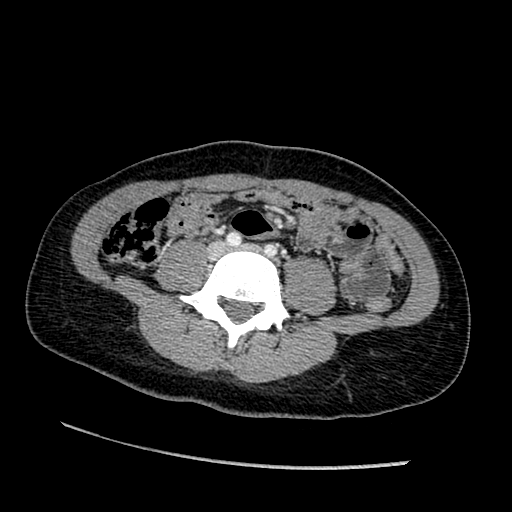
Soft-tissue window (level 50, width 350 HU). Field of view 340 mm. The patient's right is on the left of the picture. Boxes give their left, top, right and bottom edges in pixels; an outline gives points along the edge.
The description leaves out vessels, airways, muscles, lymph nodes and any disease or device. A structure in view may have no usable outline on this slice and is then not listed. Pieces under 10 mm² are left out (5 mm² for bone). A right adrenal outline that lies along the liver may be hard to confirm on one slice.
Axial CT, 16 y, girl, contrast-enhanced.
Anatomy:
Small intestine at outline (190, 192) (226, 193) (227, 199) (219, 204) (219, 211) (224, 218) (240, 209) (257, 207) (267, 215) (277, 235) (272, 238) (251, 239) (230, 230) (208, 243) (202, 243) (187, 237) (168, 234) (163, 226) (173, 201) (178, 196); outline (313, 215) (330, 217) (345, 225) (362, 223) (371, 229) (373, 235) (371, 246) (383, 258) (389, 274) (389, 284) (385, 293) (367, 298) (348, 298) (342, 289) (343, 260) (317, 247) (305, 250) (298, 248) (298, 222) (303, 216). The large intestine is at outline (155, 196) (165, 196) (170, 202) (159, 233) (158, 242) (161, 250) (159, 261) (148, 268) (132, 264) (113, 264) (106, 261) (100, 253) (100, 243) (105, 231) (127, 210); outline (247, 188) (275, 190) (299, 199) (325, 202) (341, 210) (346, 210) (352, 206) (362, 210) (387, 235) (395, 247) (403, 263) (403, 272) (400, 275) (394, 273) (384, 254) (374, 243) (377, 237) (376, 232) (366, 221) (353, 220) (344, 222) (330, 215) (299, 213) (259, 199) (252, 202) (239, 202) (232, 198) (232, 193); left=365, top=296, right=391, bottom=311. The bones are at outline (236, 251) (257, 253) (273, 264) (279, 281) (281, 303) (288, 316) (281, 321) (280, 329) (274, 322) (265, 330) (255, 326) (241, 334) (230, 347) (227, 330) (216, 320) (206, 318) (180, 297) (198, 292) (218, 260) with a hole (218, 295) (252, 302) (261, 301) (265, 303) (265, 308) (246, 322) (235, 324) (217, 304). Skin surface at outline (221, 140) (311, 148) (351, 160) (394, 187) (438, 229) (461, 267) (470, 315) (465, 360) (454, 381) (443, 392) (418, 405) (374, 417) (327, 421) (235, 417) (195, 403) (151, 397) (65, 359) (37, 341) (26, 319) (26, 287) (40, 240) (58, 209) (77, 191) (131, 164) (166, 152).